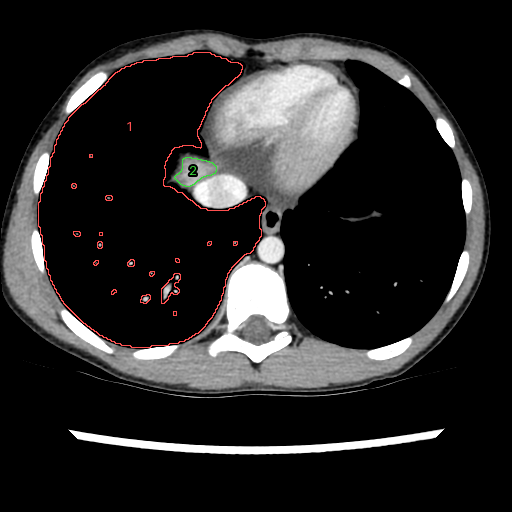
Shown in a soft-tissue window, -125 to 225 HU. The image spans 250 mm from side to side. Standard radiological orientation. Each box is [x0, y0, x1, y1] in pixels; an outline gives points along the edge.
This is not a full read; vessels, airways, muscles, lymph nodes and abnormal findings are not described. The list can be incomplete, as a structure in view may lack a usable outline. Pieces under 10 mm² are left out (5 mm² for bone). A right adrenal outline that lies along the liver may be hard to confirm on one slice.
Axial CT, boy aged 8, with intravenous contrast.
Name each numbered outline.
1: right lung
2: liver
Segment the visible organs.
Spinal canal: [241, 315, 270, 344]. The right lung is at outline 193,52 210,52 240,63 242,69 211,100 197,130 201,147 183,145 171,151 164,166 163,184 182,192 208,210 227,210 260,196 265,201 259,216 261,236 253,250 227,274 221,300 198,333 168,345 121,345 83,323 56,292 46,268 38,226 40,193 64,123 115,72 143,60 186,56 with a hole 175,273 180,275 174,283 179,291 176,294 171,292 162,303 161,289; about 102.8 cm² on this slice. Left lung at outline 348,61 374,68 409,91 427,111 455,159 465,219 463,244 453,278 435,312 412,333 376,347 341,345 309,329 292,306 284,271 286,244 281,233 284,214 295,210 314,193 360,140 360,88 346,66 with a hole 372,206 386,212 383,219 351,224 333,215 361,215; about 80.4 cm² on this slice. Heart: outline 296,64 321,68 347,88 355,103 356,128 352,139 318,178 302,188 283,190 272,182 271,160 266,145 218,150 206,134 206,119 216,98 234,83 265,69; about 30.6 cm² on this slice. The esophagus is at [262, 207, 280, 234]; about 1.0 cm² on this slice. Liver at [174, 157, 216, 186]; about 2.0 cm² on this slice. The skeleton is at [31, 231, 43, 270]; [33, 154, 48, 192]; outline 63,310 67,311 97,336 112,350 111,352 107,352 97,348 74,333 66,324 61,315 61,312; outline 99,73 103,73 105,75 105,78 100,85 75,108 71,111 67,111 66,108 68,102 75,92 89,79; [134, 346, 176, 359]; outline 249,264 270,269 281,278 288,313 281,323 271,322 262,314 251,314 230,332 254,345 270,342 281,332 286,332 291,340 258,362 240,351 224,350 211,355 209,352 211,345 228,333 226,306 230,279 238,269; outline 407,338 411,340 409,345 404,351 396,356 383,360 378,360 373,359 368,355 368,352 371,350 388,346; [401, 77, 408, 85]; [437, 119, 454, 146]; [448, 252, 469, 299]; [462, 180, 472, 212]. Outer skin contour at outline 183,30 217,30 247,37 308,32 370,42 410,63 445,105 461,130 483,178 489,207 489,246 483,274 466,309 445,337 411,368 356,389 319,395 199,396 166,393 123,381 58,348 28,327 1,297 1,211 26,148 44,118 75,77 99,56 134,40.